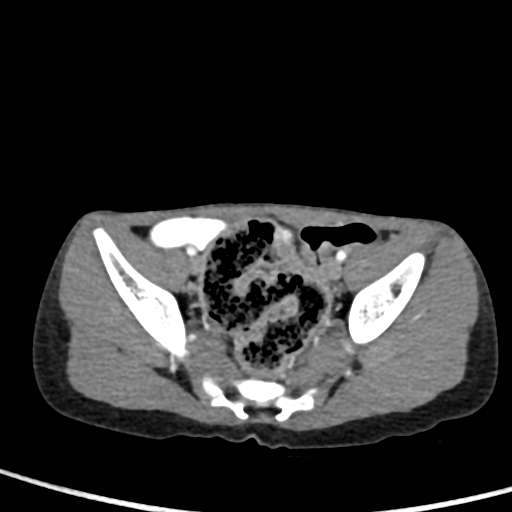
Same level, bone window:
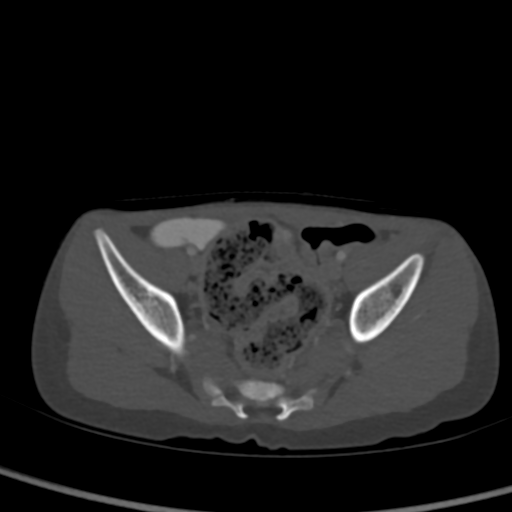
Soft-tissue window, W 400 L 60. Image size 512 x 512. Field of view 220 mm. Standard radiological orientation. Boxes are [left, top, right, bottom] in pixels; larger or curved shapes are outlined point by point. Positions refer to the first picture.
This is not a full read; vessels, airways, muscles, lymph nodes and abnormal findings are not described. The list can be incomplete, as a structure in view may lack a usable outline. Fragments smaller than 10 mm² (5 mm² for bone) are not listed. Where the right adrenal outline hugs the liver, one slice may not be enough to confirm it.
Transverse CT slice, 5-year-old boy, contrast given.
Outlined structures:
- Small intestine: outline 180,217 214,217 222,219 226,225 209,241 202,251 199,251 190,244 168,248 157,248 153,246 149,239 149,233 153,225 162,220; [281, 228, 293, 245]
- Large intestine: outline 248,217 273,221 279,228 280,243 292,248 300,263 259,265 240,283 241,290 259,272 274,274 290,270 309,274 329,290 328,313 297,355 292,355 278,341 265,335 223,335 208,324 202,312 198,291 202,258 217,236; outline 350,220 362,221 371,225 377,231 378,239 368,246 353,244 346,248 334,249 329,253 328,259 317,264 310,263 303,257 301,249 304,245 297,237 298,231 302,226 306,224 336,224
- Rectum: outline 246,337 268,338 283,348 289,357 283,370 270,379 253,375 244,370 236,360 234,350 236,344
- Bones: outline 98,228 109,236 125,260 139,274 170,293 175,299 185,334 186,352 182,356 173,354 157,341 139,322 118,293 94,236 94,231; outline 206,379 209,379 218,387 223,396 228,401 232,403 242,403 242,410 247,415 247,417 244,419 238,417 235,412 227,406 212,405 211,402 213,397 205,390 203,385; outline 247,380 256,380 270,383 273,382 283,388 283,392 281,394 283,397 292,400 300,398 310,390 314,390 310,395 313,400 313,406 309,409 298,409 293,411 287,418 280,421 276,418 276,416 282,411 282,409 276,404 278,398 275,397 260,403 254,399 245,397 241,393 237,384; outline 413,253 421,254 424,261 419,279 408,301 379,335 367,342 357,343 353,340 349,330 349,313 354,298 360,291 389,273
- Skin surface: outline 225,201 293,203 362,216 426,218 453,229 475,256 493,304 498,369 493,389 485,402 466,416 416,435 335,449 276,449 213,439 144,438 88,425 54,409 43,397 35,379 33,330 46,277 74,224 83,216 99,210 155,210